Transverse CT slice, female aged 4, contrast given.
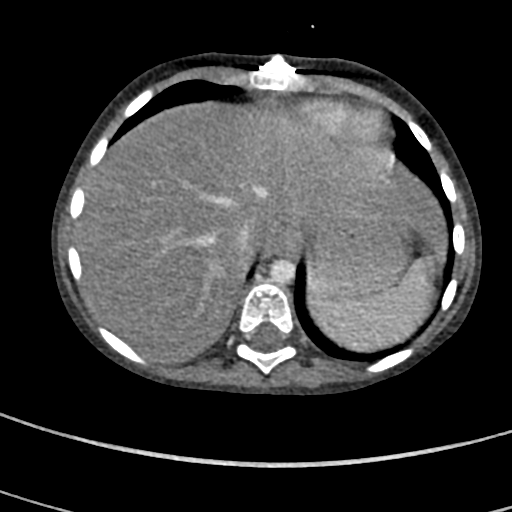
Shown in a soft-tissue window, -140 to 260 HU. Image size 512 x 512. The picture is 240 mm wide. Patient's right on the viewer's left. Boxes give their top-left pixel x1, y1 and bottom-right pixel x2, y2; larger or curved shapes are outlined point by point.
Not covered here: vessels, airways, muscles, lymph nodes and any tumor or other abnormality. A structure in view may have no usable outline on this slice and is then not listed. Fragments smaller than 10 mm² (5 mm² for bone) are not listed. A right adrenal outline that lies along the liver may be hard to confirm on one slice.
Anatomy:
Spinal canal at x1=250 y1=323 x2=283 y2=353. Right lung at outline [190, 80, 202, 80, 218, 86, 232, 86, 237, 90, 219, 97, 209, 97, 198, 101, 186, 101, 184, 103, 177, 103, 169, 107, 164, 107, 144, 117, 118, 136, 117, 133, 121, 126, 153, 98, 175, 84]. The left lung is at outline [301, 315, 306, 319, 306, 323, 309, 326, 311, 326, 311, 329, 313, 331, 317, 331, 330, 347, 336, 348, 339, 351, 344, 352, 346, 354, 354, 354, 359, 357, 337, 357, 324, 350, 309, 335, 305, 329, 301, 320]; outline [397, 120, 400, 120, 409, 129, 413, 137, 427, 153, 435, 169, 435, 173, 439, 179, 446, 207, 441, 197, 432, 186, 398, 155, 396, 151, 396, 139, 398, 137]. The heart is at outline [313, 98, 337, 98, 358, 106, 381, 111, 384, 116, 384, 124, 380, 137, 369, 145, 353, 145, 332, 137, 295, 107, 297, 102]. The esophagus is at x1=278 y1=225 x2=300 y2=251. The liver is at outline [195, 103, 256, 106, 302, 120, 341, 144, 388, 150, 435, 197, 446, 233, 445, 261, 440, 263, 418, 234, 394, 223, 335, 225, 310, 237, 294, 223, 286, 222, 254, 248, 241, 276, 231, 311, 218, 335, 205, 348, 193, 357, 173, 361, 152, 359, 138, 353, 109, 328, 86, 286, 81, 261, 84, 195, 95, 169, 122, 136, 166, 110]. Spleen: outline [422, 257, 430, 257, 434, 262, 432, 305, 426, 318, 402, 340, 371, 350, 354, 349, 333, 339, 312, 316, 308, 294, 340, 301, 372, 296, 397, 285, 411, 265]. The stomach is at outline [364, 225, 389, 225, 400, 231, 406, 256, 403, 274, 392, 285, 366, 295, 342, 298, 326, 294, 315, 279, 315, 241, 335, 228]. Bones at x1=69 y1=248 x2=80 y2=278; x1=70 y1=189 x2=83 y2=217; x1=90 y1=138 x2=107 y2=164; outline [101, 328, 114, 335, 129, 347, 141, 361, 135, 361, 116, 350, 104, 338, 100, 331]; x1=125 y1=91 x2=151 y2=116; outline [242, 344, 255, 352, 263, 354, 276, 352, 287, 347, 293, 348, 295, 353, 291, 357, 275, 364, 266, 373, 249, 359, 246, 359, 239, 355, 238, 347]; x1=240 y1=284 x2=291 y2=332; x1=250 y1=70 x2=303 y2=90; x1=369 y1=350 x2=411 y2=371; x1=409 y1=122 x2=430 y2=149; x1=441 y1=173 x2=456 y2=201; x1=442 y1=280 x2=456 y2=309; x1=453 y1=225 x2=464 y2=253. Skin surface: outline [204, 53, 243, 56, 286, 54, 357, 62, 400, 84, 440, 126, 473, 194, 481, 230, 481, 268, 475, 296, 462, 323, 422, 360, 389, 378, 332, 395, 268, 396, 200, 391, 171, 387, 129, 371, 96, 349, 77, 328, 58, 290, 51, 248, 53, 213, 68, 169, 97, 118, 126, 85, 160, 64].